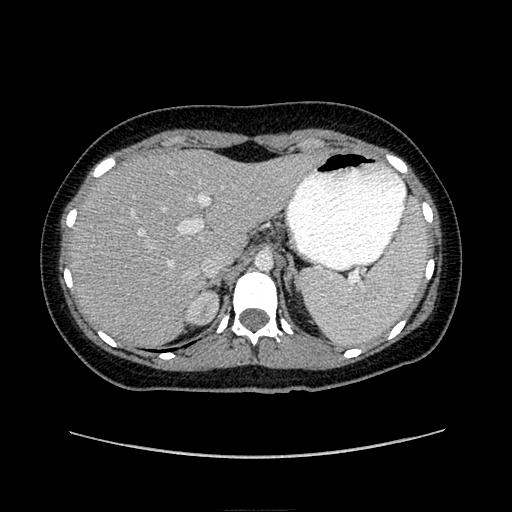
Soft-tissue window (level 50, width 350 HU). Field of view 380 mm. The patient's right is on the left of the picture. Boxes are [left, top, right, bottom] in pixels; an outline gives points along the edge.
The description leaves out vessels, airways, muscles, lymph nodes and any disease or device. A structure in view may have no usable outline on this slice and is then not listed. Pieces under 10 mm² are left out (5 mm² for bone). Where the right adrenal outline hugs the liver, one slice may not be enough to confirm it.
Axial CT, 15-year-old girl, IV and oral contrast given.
Structures:
| Structure | Location |
|---|---|
| Spinal canal | [239, 308, 269, 330] |
| Liver | outline 194,149 210,150 241,163 266,162 304,152 321,155 301,177 278,212 249,231 245,247 238,257 209,278 190,300 183,315 184,325 172,339 159,345 126,341 94,320 76,289 72,243 80,213 96,184 126,160 155,152 |
| Spleen | outline 410,195 417,200 426,235 423,271 410,301 377,338 354,345 332,341 321,330 302,297 301,271 314,266 351,281 362,277 396,237 |
| Stomach | outline 341,150 365,150 377,155 400,176 405,186 401,217 382,253 365,265 347,270 323,267 302,258 292,247 286,226 286,207 298,186 320,162 |
| Left adrenal gland | outline 287,253 291,254 292,265 297,274 298,286 297,287 294,276 292,274 290,290 287,286 285,277 285,271 288,266 286,257 |
| Right kidney | [186, 291, 218, 327] |
| Bones | [64, 269, 72, 286]; [66, 210, 76, 226]; outline 110,158 114,161 114,164 102,174 95,176 93,173 98,165; [98, 331, 116, 346]; [160, 352, 174, 359]; [217, 316, 228, 332]; outline 251,272 264,274 273,282 277,301 275,322 277,329 281,332 281,334 277,333 273,336 260,335 255,343 252,342 249,336 238,335 232,329 236,316 233,303 236,285 241,277 with a hole 247,307 261,308 270,317 269,321 253,334 238,320 240,312; [281, 319, 292, 334]; [344, 348, 360, 357]; outline 388,156 393,156 401,160 406,166 406,170 404,172 401,172 394,167 389,162 387,158; [389, 321, 404, 338]; [422, 203, 432, 221]; [425, 260, 433, 278] |
| Skin surface | outline 306,100 355,106 388,121 420,150 447,192 459,229 461,281 453,314 436,346 424,357 406,365 361,381 318,391 138,391 115,385 95,373 71,349 54,324 40,274 40,244 46,215 57,190 77,160 109,129 145,112 193,104 251,106 |